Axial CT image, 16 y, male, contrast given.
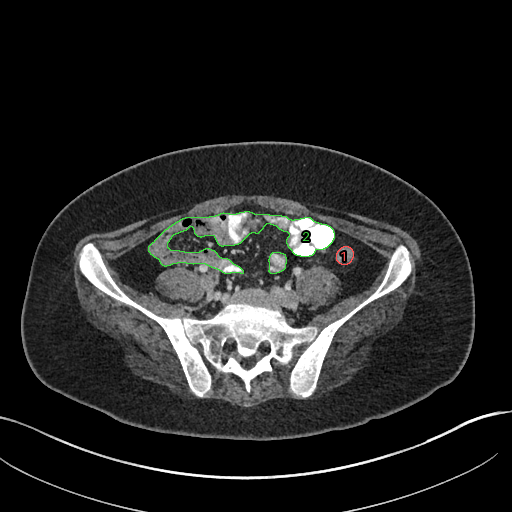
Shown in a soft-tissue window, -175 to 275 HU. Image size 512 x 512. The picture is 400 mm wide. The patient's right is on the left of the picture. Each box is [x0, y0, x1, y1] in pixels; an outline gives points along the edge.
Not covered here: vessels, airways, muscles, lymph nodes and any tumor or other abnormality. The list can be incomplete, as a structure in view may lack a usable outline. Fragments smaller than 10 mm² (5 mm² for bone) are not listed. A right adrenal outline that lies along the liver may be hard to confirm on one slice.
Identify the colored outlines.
1: large intestine
2: small intestine
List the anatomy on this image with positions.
| Structure | Location |
|---|---|
| Small intestine | outline 244,211 281,215 292,220 310,217 330,226 334,238 327,247 316,249 309,256 294,254 286,243 289,234 269,223 258,233 252,232 234,245 221,246 213,235 197,236 191,226 174,234 167,243 171,250 185,252 209,248 239,266 243,273 224,273 204,263 178,262 164,266 148,251 148,246 165,229 182,218; [268, 252, 286, 273] |
| Large intestine | [336, 246, 353, 264] |
| Bones | outline 88,244 97,250 118,288 133,302 158,317 178,318 182,324 184,319 204,321 214,318 230,304 242,304 277,311 280,314 278,319 291,328 311,327 315,328 315,333 308,341 296,343 286,362 271,357 271,370 254,376 249,381 249,391 240,376 219,369 206,357 204,346 198,339 189,340 210,377 209,388 200,396 190,387 180,359 161,325 136,307 102,291 82,272 80,258 with a hole 230,336 238,342 238,351 244,356 253,353 255,345 264,339 270,342 272,350 248,371 231,357 221,366 220,342; outline 401,246 406,249 411,266 407,276 397,287 362,306 334,332 321,363 315,387 305,397 296,393 291,387 290,379 292,371 302,354 324,328 347,315 378,289 384,280 392,256 |
| Skin surface | outline 233,142 296,142 354,156 404,180 443,213 467,255 475,301 475,324 469,353 459,372 446,385 394,415 352,429 301,439 246,441 157,433 131,427 55,391 38,378 24,351 20,323 36,249 58,213 91,186 139,162 186,148 |